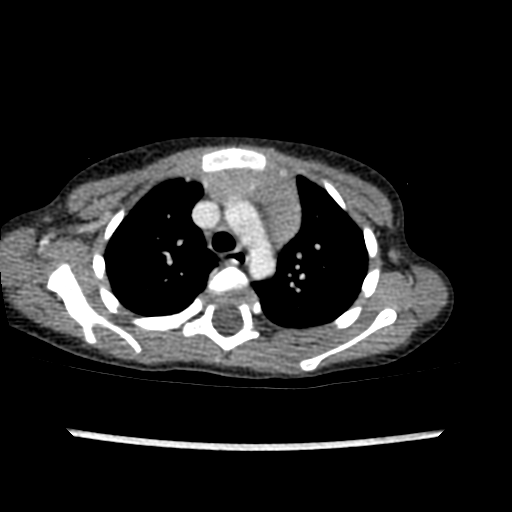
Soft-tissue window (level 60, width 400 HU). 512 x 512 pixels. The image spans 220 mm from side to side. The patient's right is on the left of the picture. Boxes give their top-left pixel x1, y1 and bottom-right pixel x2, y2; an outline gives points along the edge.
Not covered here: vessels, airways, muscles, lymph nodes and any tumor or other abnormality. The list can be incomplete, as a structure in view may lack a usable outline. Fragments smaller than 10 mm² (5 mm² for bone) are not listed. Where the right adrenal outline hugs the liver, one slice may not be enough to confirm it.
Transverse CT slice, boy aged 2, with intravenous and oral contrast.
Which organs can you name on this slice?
Right lung, thymus, spinal canal, esophagus and left lung.
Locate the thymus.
Outline [240, 169, 260, 170, 275, 174, 288, 180, 294, 187, 299, 204, 299, 222, 294, 234, 281, 245, 277, 247, 274, 245, 268, 215, 262, 204, 256, 199, 246, 195, 229, 195, 215, 199, 210, 195, 208, 181, 213, 174]; about 6.5 cm² on this slice.
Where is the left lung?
Outline [300, 179, 323, 190, 356, 226, 363, 238, 367, 261, 359, 290, 343, 311, 328, 321, 294, 326, 277, 323, 266, 314, 255, 284, 274, 278, 281, 253, 302, 228] with a hole [297, 250, 304, 255, 302, 270, 306, 273, 306, 279, 297, 282, 302, 289, 299, 294, 288, 287, 285, 275, 294, 271, 293, 265, 297, 261, 294, 253]; about 17.1 cm² on this slice.
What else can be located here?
- Right lung: outline [180, 178, 195, 182, 202, 188, 203, 192, 190, 215, 207, 246, 211, 246, 212, 238, 218, 232, 229, 234, 235, 244, 217, 254, 205, 287, 185, 308, 163, 315, 136, 313, 115, 295, 106, 271, 105, 251, 119, 225, 148, 192, 165, 181]; about 20.6 cm² on this slice
- Spinal canal: x1=213 y1=305 x2=240 y2=332
- Esophagus: x1=222 y1=249 x2=248 y2=267
- Skeleton: outline [62, 264, 67, 264, 69, 266, 88, 305, 109, 323, 129, 334, 138, 344, 140, 348, 138, 352, 117, 332, 98, 323, 93, 324, 91, 327, 95, 341, 93, 343, 87, 341, 83, 327, 68, 313, 63, 299, 47, 286, 51, 274]; x1=93 y1=254 x2=104 y2=278; x1=100 y1=287 x2=118 y2=312; x1=104 y1=211 x2=123 y2=238; outline [196, 299, 200, 300, 201, 308, 177, 327, 172, 327, 165, 330, 149, 330, 139, 326, 134, 322, 134, 320, 140, 318, 171, 316, 179, 314, 188, 308]; outline [242, 304, 246, 304, 249, 308, 252, 323, 251, 330, 257, 332, 257, 337, 248, 339, 230, 349, 225, 350, 205, 334, 195, 333, 193, 335, 187, 336, 183, 333, 184, 326, 187, 323, 199, 319, 205, 313, 206, 308, 209, 305, 212, 305, 214, 307, 211, 318, 211, 324, 213, 328, 221, 336, 233, 336, 244, 326, 244, 321, 239, 308]; x1=202 y1=148 x2=265 y2=171; x1=209 y1=266 x2=247 y2=292; x1=254 y1=304 x2=259 y2=311; outline [386, 308, 392, 309, 396, 314, 396, 318, 392, 323, 373, 331, 354, 344, 344, 349, 327, 355, 313, 369, 306, 370, 301, 367, 300, 363, 302, 361, 328, 352, 358, 336, 365, 331, 373, 323, 379, 313]; outline [325, 182, 330, 184, 336, 190, 345, 205, 344, 207, 342, 207, 328, 192, 324, 183]; x1=335 y1=307 x2=360 y2=328; x1=362 y1=269 x2=379 y2=297; x1=364 y1=228 x2=377 y2=256
- Outer skin contour: outline [190, 136, 247, 136, 306, 143, 354, 158, 378, 172, 399, 198, 410, 243, 449, 282, 452, 305, 444, 324, 419, 347, 391, 363, 298, 380, 241, 380, 190, 372, 148, 372, 114, 367, 77, 357, 19, 329, 1, 304, 1, 225, 45, 203, 79, 172, 99, 160, 152, 142]